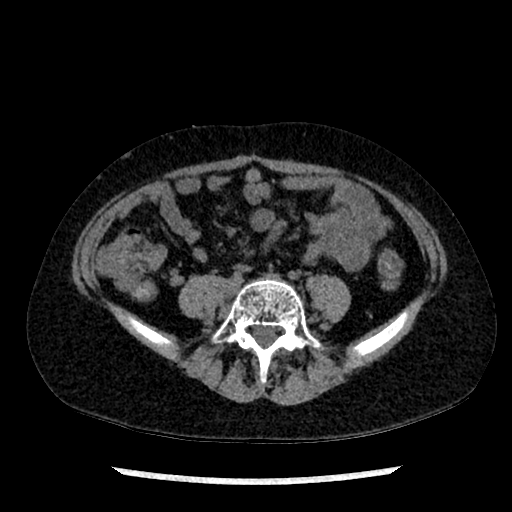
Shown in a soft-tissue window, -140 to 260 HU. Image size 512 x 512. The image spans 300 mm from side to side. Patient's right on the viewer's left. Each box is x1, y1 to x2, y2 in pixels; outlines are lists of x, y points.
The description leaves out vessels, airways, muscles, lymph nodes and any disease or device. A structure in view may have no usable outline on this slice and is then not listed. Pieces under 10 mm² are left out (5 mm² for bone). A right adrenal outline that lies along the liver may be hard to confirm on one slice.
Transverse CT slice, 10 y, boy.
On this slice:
Small intestine at outline [158, 182, 166, 182, 169, 184, 173, 192, 173, 200, 177, 209, 185, 218, 188, 218, 191, 221, 193, 226, 198, 231, 199, 237, 192, 244, 189, 245, 181, 235, 170, 227, 160, 214, 159, 207, 151, 201, 138, 203, 123, 217, 118, 215, 118, 213, 144, 187]; x1=143 y1=241 x2=167 y2=271; x1=174 y1=178 x2=200 y2=194; x1=191 y1=246 x2=206 y2=262; x1=206 y1=175 x2=231 y2=190; x1=232 y1=263 x2=251 y2=271; x1=242 y1=182 x2=271 y2=205; outline [259, 207, 271, 209, 277, 218, 284, 220, 286, 223, 285, 229, 281, 236, 271, 249, 264, 255, 261, 255, 259, 253, 259, 247, 268, 231, 266, 229, 260, 232, 254, 231, 249, 224, 250, 213, 255, 208]; outline [288, 175, 338, 176, 365, 186, 374, 195, 381, 212, 391, 217, 395, 227, 374, 245, 373, 255, 362, 269, 345, 271, 335, 259, 322, 254, 314, 264, 302, 262, 308, 244, 318, 238, 310, 233, 303, 213, 308, 211, 322, 215, 329, 212, 332, 208, 328, 199, 334, 189, 332, 187, 323, 193, 287, 189, 280, 183, 280, 178]. Large intestine at outline [125, 226, 133, 226, 139, 229, 143, 235, 144, 242, 141, 253, 145, 273, 159, 289, 158, 295, 151, 301, 141, 302, 133, 299, 128, 293, 118, 290, 108, 277, 99, 274, 95, 269, 95, 256, 98, 249, 112, 241]; x1=376 y1=246 x2=404 y2=291. Urinary bladder at x1=245 y1=168 x2=261 y2=181. Bones: outline [131, 319, 135, 320, 159, 334, 168, 340, 168, 343, 157, 343, 150, 340, 135, 328, 131, 322]; outline [266, 280, 283, 283, 293, 290, 303, 309, 307, 331, 319, 345, 316, 347, 314, 345, 299, 320, 293, 331, 306, 343, 291, 350, 283, 346, 274, 350, 264, 375, 265, 380, 262, 381, 260, 361, 253, 348, 243, 348, 235, 339, 214, 343, 212, 336, 227, 319, 238, 292, 250, 284] with a hole [228, 320, 235, 325, 236, 331, 230, 336, 219, 339, 219, 333] with a hole [257, 323, 273, 323, 285, 329, 272, 348, 264, 349, 258, 341, 243, 333, 245, 325]; outline [403, 313, 406, 314, 406, 317, 402, 326, 386, 342, 372, 351, 364, 354, 359, 353, 355, 349, 357, 345, 379, 333]. The skin surface is at outline [284, 121, 333, 126, 379, 144, 411, 166, 451, 209, 485, 274, 497, 322, 493, 348, 470, 393, 453, 407, 408, 425, 360, 437, 307, 443, 277, 440, 217, 442, 165, 437, 96, 419, 63, 403, 47, 386, 34, 363, 28, 346, 26, 319, 42, 260, 56, 228, 72, 203, 113, 161, 161, 134, 197, 125, 254, 125].